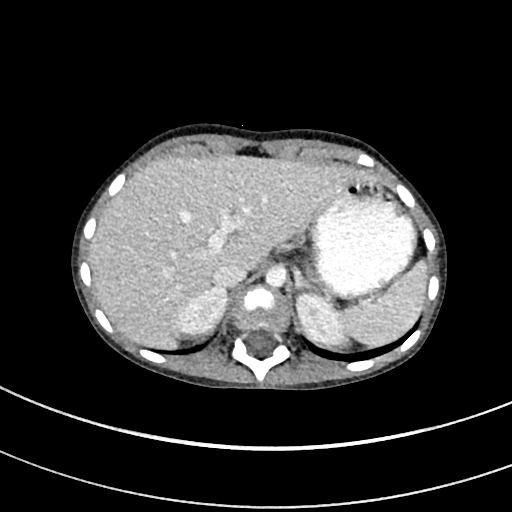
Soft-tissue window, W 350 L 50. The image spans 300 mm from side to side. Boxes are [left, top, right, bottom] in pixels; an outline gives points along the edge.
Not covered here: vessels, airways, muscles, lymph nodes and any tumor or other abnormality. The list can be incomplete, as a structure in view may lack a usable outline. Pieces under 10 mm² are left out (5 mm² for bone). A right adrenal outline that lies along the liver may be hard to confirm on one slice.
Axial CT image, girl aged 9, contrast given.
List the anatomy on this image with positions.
Liver: outline 210,154 358,168 380,180 349,183 332,194 291,237 272,246 249,271 233,264 217,267 211,273 211,284 189,298 176,312 172,328 179,345 175,349 141,345 114,327 98,298 89,259 96,225 114,195 147,163 163,156
Right kidney: [175, 286, 227, 339]
Vertebral canal: [244, 327, 275, 354]
Left adrenal: outline 293,266 297,266 304,278 310,284 317,287 322,293 310,289 297,290 294,285
Left kidney: [295, 293, 351, 348]
Stomach: outline 364,182 379,183 395,196 413,220 418,237 406,266 388,285 368,297 345,300 329,293 310,271 311,228 315,216 331,197 348,186
Left lung: [331, 352, 377, 359]
Spleen: outline 421,257 425,258 427,266 425,296 419,316 411,328 394,341 371,348 347,332 341,323 340,311 346,306 379,294
Bone: [80, 263, 90, 285]; [84, 219, 95, 238]; [95, 310, 112, 331]; [109, 175, 124, 195]; [140, 350, 164, 362]; outline 237,339 239,339 242,342 246,349 245,352 249,356 260,361 263,361 271,357 273,355 274,350 281,345 286,348 289,354 285,359 270,367 263,378 259,380 249,366 234,357 233,350 235,346 235,341; [244, 288, 273, 309]; [347, 360, 373, 371]; [358, 154, 373, 165]; [396, 185, 414, 206]; [401, 331, 419, 351]; [423, 229, 434, 250]; [428, 277, 438, 299]
Body surface (skin): outline 194,123 224,124 250,130 306,128 344,134 375,149 412,184 441,228 447,272 437,317 423,343 410,357 378,375 336,387 309,390 225,389 186,383 146,369 121,355 99,335 80,303 72,277 72,243 78,220 103,181 134,151 162,132